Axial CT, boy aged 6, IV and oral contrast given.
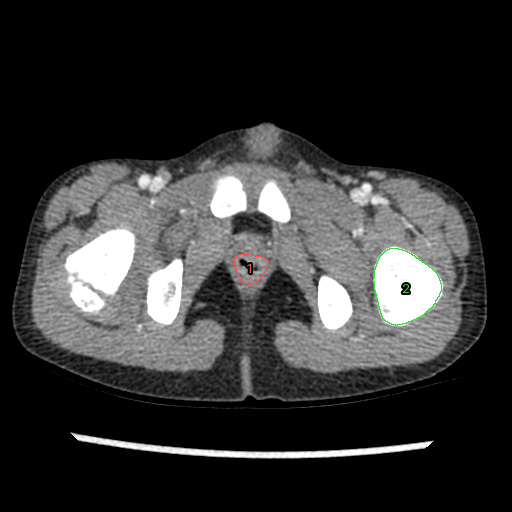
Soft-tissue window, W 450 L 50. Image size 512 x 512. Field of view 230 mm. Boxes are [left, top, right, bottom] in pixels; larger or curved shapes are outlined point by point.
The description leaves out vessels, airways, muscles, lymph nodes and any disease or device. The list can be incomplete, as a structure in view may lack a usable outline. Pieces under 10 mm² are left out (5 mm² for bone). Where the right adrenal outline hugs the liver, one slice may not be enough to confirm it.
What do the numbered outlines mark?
1: rectum
2: upper left femur
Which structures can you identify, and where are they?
Rectum at outline 239,254 251,254 261,256 267,259 268,263 265,271 256,282 247,284 239,277 234,264 234,258. The prostate gland is at [238, 233, 262, 252]. Upper right femur at outline 115,230 131,232 134,248 127,271 115,291 110,295 96,289 71,273 66,261 73,253 107,232; outline 72,276 103,301 101,307 95,310 86,310 76,303 72,294 72,287 68,282 68,278. The upper left femur is at outline 389,248 402,249 414,255 437,273 441,283 441,291 431,308 420,317 397,325 382,318 373,281 377,260. Remaining bones at [102, 301, 109, 309]; outline 176,259 180,260 182,263 180,305 172,322 169,324 161,324 154,320 147,312 146,300 148,279 154,272 165,268; outline 226,176 233,176 240,181 242,185 242,190 245,193 246,207 245,209 237,211 229,216 218,217 214,215 212,212 210,204 216,190 216,182 220,178; outline 270,181 274,182 288,205 290,211 290,218 285,222 275,220 258,209 260,193 264,186; outline 323,276 327,276 335,280 346,291 351,303 351,315 347,321 334,330 328,329 324,326 318,310 318,285 320,279; [415, 316, 424, 323]. Body surface (skin): outline 259,124 284,128 345,162 429,176 448,185 464,199 475,218 481,240 486,316 479,336 462,356 440,373 422,381 354,397 303,402 199,402 155,398 114,389 52,365 22,344 12,316 20,263 35,208 46,189 59,176 76,166 97,160 176,156 217,135.